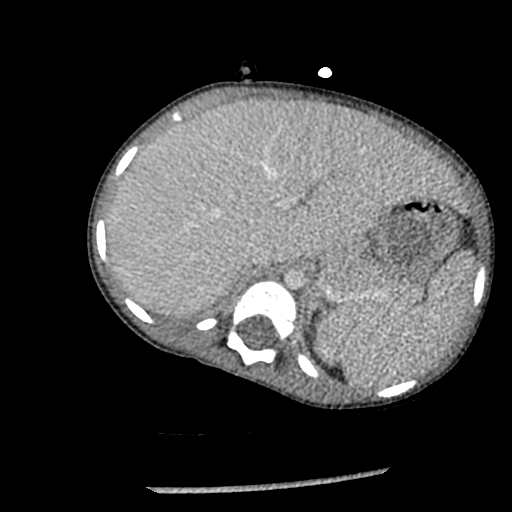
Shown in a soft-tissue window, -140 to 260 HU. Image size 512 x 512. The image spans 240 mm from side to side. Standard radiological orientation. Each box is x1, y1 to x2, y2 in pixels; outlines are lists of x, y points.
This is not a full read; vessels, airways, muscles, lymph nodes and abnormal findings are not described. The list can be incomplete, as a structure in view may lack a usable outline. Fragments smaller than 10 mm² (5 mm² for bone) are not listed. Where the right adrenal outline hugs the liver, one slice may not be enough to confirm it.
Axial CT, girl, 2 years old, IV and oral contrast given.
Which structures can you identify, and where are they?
| Structure | Location |
|---|---|
| Liver | outline [247, 100, 336, 104, 391, 126, 430, 150, 448, 167, 464, 194, 468, 212, 446, 201, 405, 197, 387, 208, 361, 234, 339, 245, 306, 255, 247, 264, 213, 300, 200, 307, 169, 314, 144, 305, 120, 281, 108, 256, 110, 218, 120, 189, 136, 161, 158, 138, 210, 110] |
| Vertebral canal | outline [258, 315, 265, 316, 271, 321, 277, 333, 276, 340, 269, 347, 262, 349, 251, 349, 242, 340, 239, 332, 239, 326, 244, 319] |
| Left kidney | outline [325, 310, 332, 310, 335, 314, 337, 321, 340, 352, 339, 358, 336, 362, 330, 362, 325, 359, 321, 352, 317, 339, 317, 322, 320, 315] |
| Spleen | outline [465, 251, 475, 253, 471, 291, 459, 322, 438, 358, 422, 372, 401, 381, 377, 386, 352, 384, 342, 363, 338, 308, 351, 303, 410, 307, 429, 290, 444, 266] |
| Bone | x1=96 y1=221 x2=106 y2=259; x1=116 y1=147 x2=136 y2=174; x1=126 y1=299 x2=151 y2=322; x1=174 y1=113 x2=180 y2=120; x1=197 y1=318 x2=215 y2=330; outline [230, 334, 235, 334, 248, 349, 255, 351, 263, 349, 271, 350, 274, 354, 272, 360, 270, 362, 258, 360, 250, 364, 247, 364, 243, 360, 241, 354, 237, 350, 228, 345]; outline [266, 281, 279, 284, 289, 293, 294, 302, 295, 317, 291, 322, 293, 329, 284, 337, 280, 335, 272, 320, 263, 313, 251, 315, 238, 322, 235, 322, 233, 319, 235, 307, 242, 296, 253, 285]; x1=299 y1=356 x2=316 y2=376; x1=378 y1=381 x2=414 y2=396; x1=473 y1=269 x2=484 y2=303 |
| Body surface (skin) | outline [250, 78, 322, 86, 393, 110, 448, 144, 479, 180, 489, 203, 495, 236, 493, 277, 487, 304, 471, 342, 456, 364, 435, 383, 413, 396, 374, 408, 323, 409, 306, 405, 151, 345, 118, 317, 101, 293, 88, 258, 88, 216, 98, 182, 116, 151, 140, 125, 180, 96, 208, 84] |